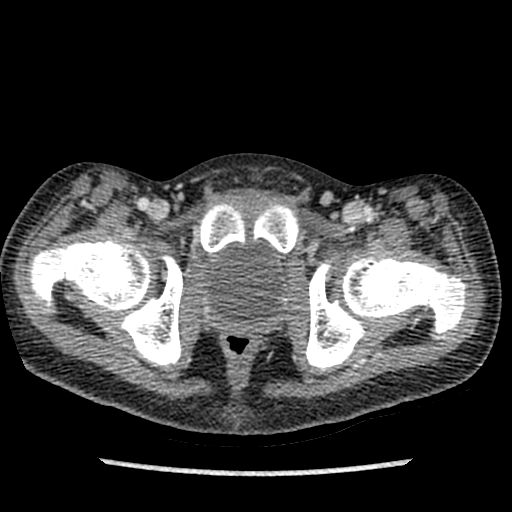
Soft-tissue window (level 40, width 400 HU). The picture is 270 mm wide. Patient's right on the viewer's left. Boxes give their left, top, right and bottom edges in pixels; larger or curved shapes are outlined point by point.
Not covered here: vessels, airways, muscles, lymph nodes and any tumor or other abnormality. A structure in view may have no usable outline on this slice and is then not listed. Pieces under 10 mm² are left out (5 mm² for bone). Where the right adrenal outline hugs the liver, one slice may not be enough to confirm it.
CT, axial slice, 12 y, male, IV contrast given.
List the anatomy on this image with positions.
- Bladder: outline (243, 241) (256, 241) (269, 246) (280, 257) (285, 268) (285, 310) (276, 323) (265, 329) (229, 328) (212, 323) (205, 314) (204, 290) (214, 258) (224, 248); area 17.5 cm²
- Rectum: left=220, top=330, right=257, bottom=363; area 2.6 cm²
- Upper right femur: outline (96, 241) (122, 242) (143, 254) (148, 266) (148, 284) (134, 304) (117, 309) (104, 307) (68, 279) (58, 279) (52, 283) (48, 302) (36, 294) (31, 282) (31, 269) (39, 254) (63, 246); area 16.4 cm²
- Upper left femur: outline (375, 257) (415, 262) (455, 275) (464, 286) (464, 306) (458, 322) (438, 332) (436, 312) (419, 303) (390, 315) (360, 315) (352, 311) (344, 300) (344, 279) (353, 267); area 16.7 cm²
- Remaining bones: outline (165, 256) (171, 258) (181, 272) (182, 291) (177, 324) (180, 355) (174, 363) (159, 364) (144, 357) (136, 348) (133, 338) (121, 326) (127, 316) (142, 308) (151, 299) (156, 300) (162, 295) (168, 271); left=200, top=205, right=244, bottom=252; left=254, top=206, right=297, bottom=252; outline (323, 264) (328, 265) (324, 281) (327, 301) (329, 303) (335, 301) (344, 313) (360, 323) (363, 330) (362, 336) (354, 344) (347, 357) (341, 363) (325, 368) (312, 365) (306, 356) (310, 336) (309, 283)
- Body surface (skin): outline (237, 153) (289, 158) (354, 184) (414, 174) (437, 174) (465, 188) (487, 223) (501, 285) (501, 310) (495, 339) (487, 357) (473, 375) (447, 391) (349, 421) (265, 436) (202, 434) (173, 429) (94, 403) (35, 375) (22, 359) (1, 300) (0, 250) (1, 240) (37, 188) (62, 168) (81, 162) (110, 164) (163, 179) (211, 158)